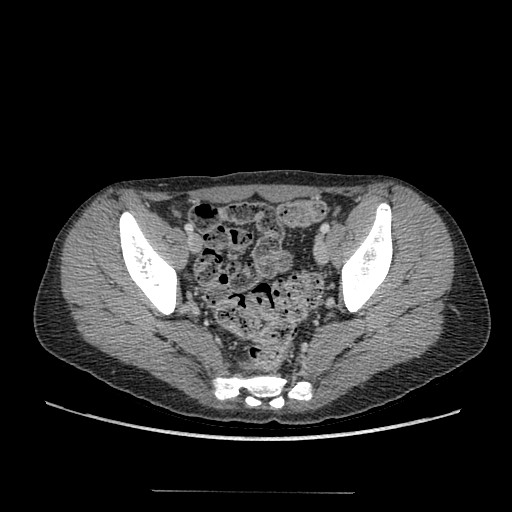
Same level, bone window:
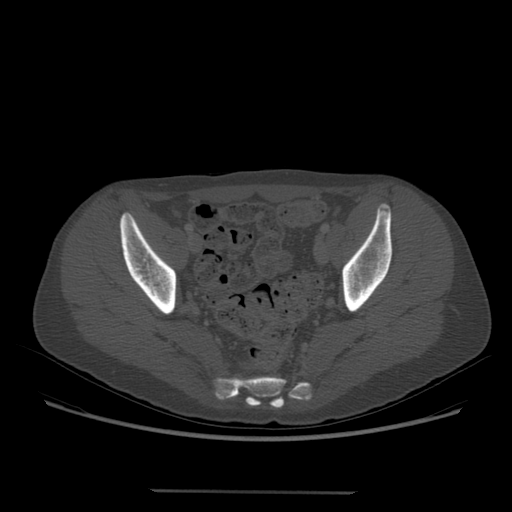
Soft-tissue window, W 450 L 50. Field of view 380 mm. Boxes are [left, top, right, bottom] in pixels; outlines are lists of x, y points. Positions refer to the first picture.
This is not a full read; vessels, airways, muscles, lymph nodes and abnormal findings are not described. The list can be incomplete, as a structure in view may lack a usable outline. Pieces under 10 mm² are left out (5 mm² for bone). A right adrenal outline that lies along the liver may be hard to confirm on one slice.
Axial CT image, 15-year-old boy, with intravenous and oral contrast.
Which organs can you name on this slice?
Small intestine, large intestine and rectum.
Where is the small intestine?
Outline 239,201 266,203 273,208 284,230 281,246 291,255 292,265 285,273 263,277 243,289 227,291 210,306 203,298 193,273 194,263 204,246 204,237 188,218 188,210 197,203 226,206.
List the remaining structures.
- Large intestine: outline 297,268 318,270 323,277 324,294 322,303 313,308 301,323 295,343 290,349 242,339 225,330 217,321 214,310 224,296 247,291 259,282 283,279; outline 298,199 314,199 327,202 330,205 330,209 324,219 312,223 308,226 294,227 284,225 278,217 278,206 284,202
- Rectum: outline 251,344 261,344 278,348 283,352 282,359 274,368 267,372 251,371 241,364 242,356 246,348
- Bones: outline 125,212 133,216 149,244 176,273 176,304 173,311 168,314 161,312 150,301 127,270 119,232 119,220; outline 261,376 274,376 284,379 286,381 281,387 279,393 276,395 258,396 251,390 243,386 241,386 238,389 237,395 230,398 219,399 215,394 217,388 215,380 217,378 228,379 235,377 240,379 248,379; [245, 396, 260, 406]; [270, 397, 284, 408]; outline 299,382 307,382 310,385 309,390 311,397 309,399 299,400 292,398 288,395 289,392; outline 382,203 388,205 391,212 392,255 390,265 384,280 375,291 361,307 351,312 343,299 341,270 369,233 376,210
- Skin surface: outline 261,170 390,176 411,184 434,199 461,231 485,293 490,327 481,351 449,373 384,405 310,427 285,427 217,423 180,415 115,389 61,361 44,348 34,326 34,306 40,282 58,233 88,198 106,186 126,180 221,176